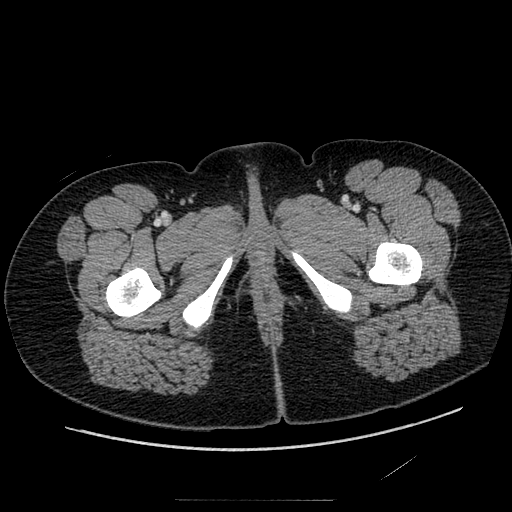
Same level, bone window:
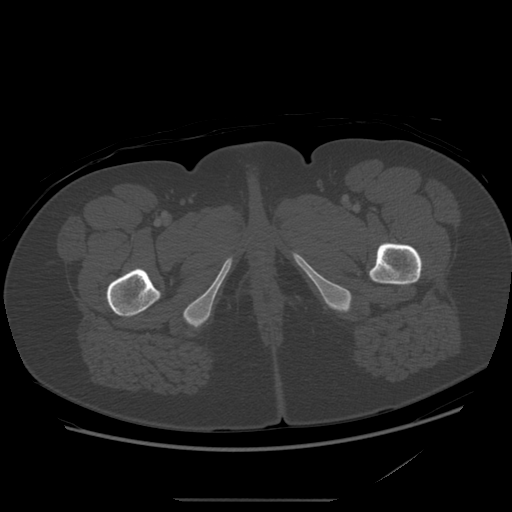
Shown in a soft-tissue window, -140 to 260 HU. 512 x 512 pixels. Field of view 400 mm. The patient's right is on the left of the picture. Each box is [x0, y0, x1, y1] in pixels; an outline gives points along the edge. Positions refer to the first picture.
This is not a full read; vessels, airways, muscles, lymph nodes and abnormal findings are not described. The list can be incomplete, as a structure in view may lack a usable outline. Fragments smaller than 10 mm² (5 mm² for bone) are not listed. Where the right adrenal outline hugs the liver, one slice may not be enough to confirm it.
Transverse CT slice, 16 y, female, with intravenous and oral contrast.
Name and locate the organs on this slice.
| Label | Position |
|---|---|
| Rectum | [258, 287, 278, 309] |
| Upper right femur | [106, 268, 160, 316] |
| Upper left femur | [368, 242, 421, 284] |
| Remaining bones | outline 230,257 230,268 213,299 210,315 197,327 191,325 184,318 183,311 191,302 200,296 211,285 226,259; outline 293,252 300,255 320,275 327,280 340,285 349,291 351,294 351,300 350,306 347,311 340,311 334,309 324,301 315,284 295,261 292,254 |
| Body surface (skin) | outline 350,139 399,140 438,152 476,179 497,207 510,232 510,291 493,349 479,370 426,397 366,417 320,425 275,423 259,429 213,431 167,429 113,417 55,393 30,372 12,332 4,302 4,284 24,232 40,209 65,185 97,170 136,162 172,162 190,168 216,150 240,144 277,142 308,156 324,144 |